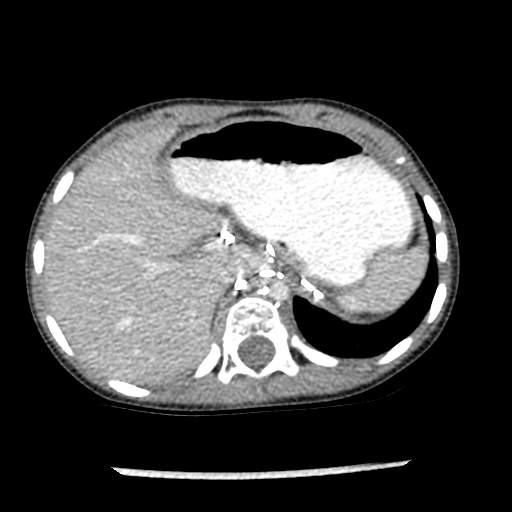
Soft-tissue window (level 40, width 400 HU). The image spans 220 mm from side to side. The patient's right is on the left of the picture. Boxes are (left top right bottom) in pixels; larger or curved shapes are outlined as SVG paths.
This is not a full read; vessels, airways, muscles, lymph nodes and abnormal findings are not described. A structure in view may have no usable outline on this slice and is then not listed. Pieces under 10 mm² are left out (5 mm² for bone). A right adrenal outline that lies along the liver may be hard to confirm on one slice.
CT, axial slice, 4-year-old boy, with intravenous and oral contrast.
Structures:
| Organ or tissue | Where |
|---|---|
| Liver | outline M158 126L177 128L156 160L159 183L164 192L186 208L223 217L225 225L217 233L224 242L256 248L267 256L269 262L264 268L235 278L224 290L211 314L209 346L195 365L172 381L144 386L100 373L81 360L52 311L45 284V263L54 217L80 174L118 141Z |
| Stomach | outline M233 117L298 120L335 128L364 142L390 165L409 194L415 215L412 239L402 249L375 253L367 262L365 277L357 284L325 285L296 269L271 241L242 226L230 209L201 203L170 191L163 170L170 145L193 128Z |
| Spinal canal | outline M253 336H263L267 338L272 343L274 348V353L271 359L265 366L259 370H256L247 365L238 354L239 345L245 339Z |
| Left lung | outline M432 262L436 283L425 313L409 333L379 353L367 356L328 353L312 344L298 325L294 313L296 298H301L311 306L353 326H371L383 322L396 314L414 296L426 278Z |
| Left kidney | (337 295 369 313) |
| Bones | (33 240 44 273); outline M47 316H51L54 319L63 334L67 344L72 351L70 355L61 347L52 335L47 324Z; (53 172 73 202); (109 380 148 396); (195 343 220 377); outline M247 297L259 298L276 306L280 323L287 333L286 343L290 357L298 369L294 375L277 369L258 377L246 373H235L227 383L219 379L218 375L224 360L223 336L229 311L235 304Z with a hole M254 329L268 337L276 349L273 359L259 374L247 367L237 355L238 345Z; outline M294 336H296L305 346L329 356L336 360L337 362L333 366H324L313 362L297 346L292 344V338Z; (379 338 411 363); (397 158 403 162); (424 195 440 222); (428 283 446 322); (436 232 447 261) |
| Skin surface | outline M182 97L255 102L305 97L335 100L379 118L409 144L427 169L447 207L458 249L457 283L449 314L423 353L385 382L350 397L227 413L162 414L117 403L86 388L60 364L35 324L26 290V247L40 199L63 163L111 120L144 104Z |